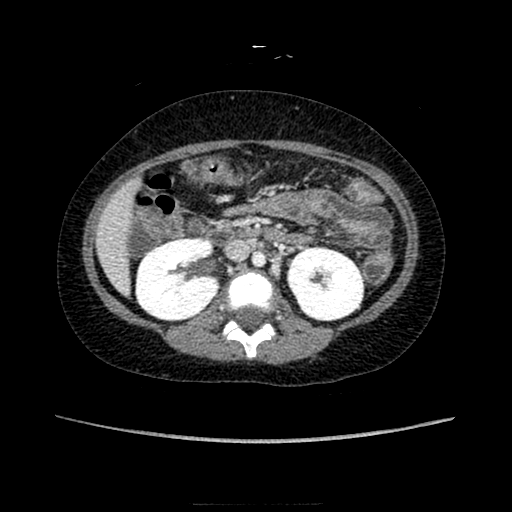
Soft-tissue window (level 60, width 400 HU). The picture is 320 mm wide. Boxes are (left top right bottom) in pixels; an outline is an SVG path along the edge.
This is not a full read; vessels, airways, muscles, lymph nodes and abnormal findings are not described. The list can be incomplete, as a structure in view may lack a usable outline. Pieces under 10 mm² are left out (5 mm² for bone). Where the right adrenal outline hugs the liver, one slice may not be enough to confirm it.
Pediatric CT, axial slice, 7 y, girl, with intravenous contrast.
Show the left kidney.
Outline M310 248H328L339 252L348 257L358 269L363 293L358 306L349 314L338 319L322 320L309 317L300 307L290 289L287 273L294 257Z.
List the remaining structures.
Liver: outline M137 178L139 182L132 200L127 236L129 294L126 296L116 289L102 266L96 250V233L102 214L113 195L127 182Z
Large intestine: outline M141 188L153 192H166L175 197L185 217L198 216L202 220V231L195 236H179L168 239L148 250L142 257L131 258L129 256V241L132 216L136 196Z; (187 155 245 187); (343 177 385 204); (363 250 393 286)
Right kidney: outline M185 238L207 240L211 244L210 252L188 263L185 270L191 277L214 278L217 289L207 305L194 315L175 320L155 317L144 310L136 296L139 265L143 258L158 246Z
Small intestine: (144 170 173 190); outline M311 188L329 190L357 206L385 208L392 217L390 244L384 247L341 248L336 244L334 232L327 224L311 225L259 213L228 217L222 212L231 206Z; (288 233 313 244)
Gallbladder: (180 159 196 172)
Duodenum: (209 227 287 245)
Spinal canal: (235 309 262 327)
Bones: outline M231 321L234 322L243 332L250 337L266 324L270 325L273 330V334L270 339L260 342L255 348V355L249 357L242 343L237 340H229L227 338V334L224 333V328Z; (229 272 271 306)
Skin surface: outline M219 90L285 92L347 112L385 138L424 182L443 227L445 262L441 288L435 309L423 331L389 364L341 381L296 388L260 383L166 381L109 365L89 351L71 328L58 294L56 257L60 228L74 192L97 161L143 119L178 100Z